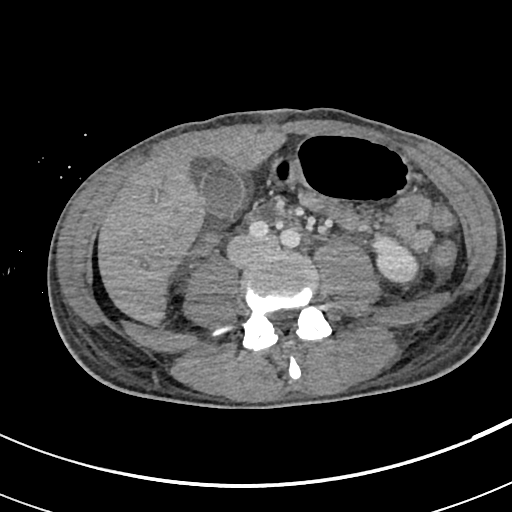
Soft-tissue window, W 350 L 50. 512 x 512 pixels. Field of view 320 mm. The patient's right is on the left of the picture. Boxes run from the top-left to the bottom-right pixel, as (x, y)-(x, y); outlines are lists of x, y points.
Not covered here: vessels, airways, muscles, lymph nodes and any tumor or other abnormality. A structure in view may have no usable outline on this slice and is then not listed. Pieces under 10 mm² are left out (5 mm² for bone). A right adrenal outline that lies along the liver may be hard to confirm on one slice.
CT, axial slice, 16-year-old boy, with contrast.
Anatomy:
Liver at outline (254, 132) (278, 133) (285, 139) (273, 153) (251, 169) (236, 167) (209, 153) (198, 154) (190, 160) (189, 175) (203, 206) (204, 217) (194, 240) (168, 276) (163, 320) (160, 325) (152, 326) (125, 313) (105, 288) (97, 251) (100, 230) (124, 183) (144, 163) (172, 150) (220, 136); 57.0 cm². Gallbladder at (199, 164)-(243, 216); 7.2 cm². The stomach is at outline (310, 134) (357, 136) (392, 148) (407, 162) (409, 182) (406, 188) (390, 201) (372, 204) (324, 197) (300, 183) (277, 187) (270, 175) (272, 165) (279, 158) (291, 155) (303, 138); 28.4 cm². Duodenum at outline (268, 202) (273, 202) (274, 208) (276, 210) (294, 216) (301, 221) (313, 245) (309, 251) (303, 253) (299, 250) (302, 239) (301, 232) (295, 227) (288, 226) (280, 219) (273, 222) (260, 219) (251, 222) (245, 227) (242, 226) (243, 218) (248, 212); 4.1 cm². Small intestine: outline (301, 192) (307, 192) (327, 200) (350, 204) (355, 209) (359, 220) (359, 225) (354, 230) (348, 230) (329, 216) (312, 211) (304, 207) (299, 202) (299, 196); (388, 195)-(434, 253); 11.7 cm². The large intestine is at (191, 231)-(222, 259); (429, 239)-(456, 269); (430, 203)-(457, 231); 7.1 cm². The left kidney is at (372, 235)-(417, 283); 6.1 cm². The bones are at (215, 328)-(226, 334); outline (249, 288) (263, 298) (268, 295) (292, 297) (304, 288) (309, 288) (311, 291) (311, 297) (303, 306) (281, 307) (264, 314) (272, 325) (277, 339) (270, 346) (259, 350) (248, 348) (243, 343) (245, 333) (243, 325) (252, 314) (252, 309) (246, 300); (289, 357)-(300, 378); (296, 306)-(331, 339). Skin surface at outline (276, 108) (336, 108) (383, 122) (437, 142) (477, 172) (495, 198) (505, 236) (503, 293) (497, 317) (487, 337) (468, 359) (436, 379) (395, 391) (326, 403) (267, 409) (223, 409) (139, 397) (100, 382) (67, 349) (49, 301) (48, 254) (64, 207) (79, 186) (103, 164) (158, 132) (221, 114).